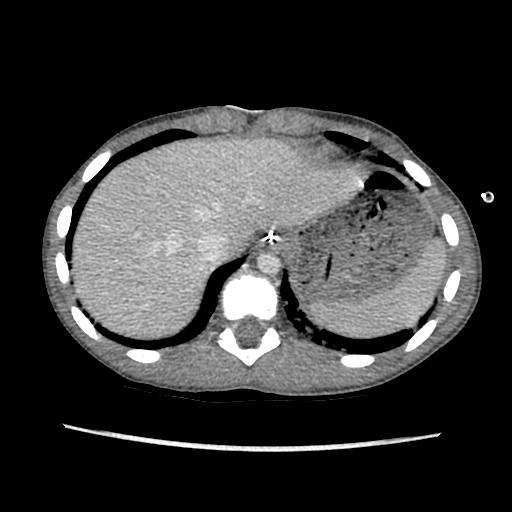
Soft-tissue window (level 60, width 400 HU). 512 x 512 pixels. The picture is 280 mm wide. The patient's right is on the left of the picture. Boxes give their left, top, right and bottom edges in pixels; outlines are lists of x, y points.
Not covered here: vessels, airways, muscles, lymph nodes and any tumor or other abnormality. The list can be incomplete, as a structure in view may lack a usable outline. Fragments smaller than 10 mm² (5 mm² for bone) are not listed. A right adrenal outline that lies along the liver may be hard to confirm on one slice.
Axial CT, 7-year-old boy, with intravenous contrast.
Structures:
Spinal canal: left=237, top=322, right=261, bottom=345
Right lung: outline (171, 129) (185, 130) (191, 133) (191, 135) (189, 137) (175, 139) (154, 146) (119, 162) (97, 183) (79, 215) (71, 238) (70, 250) (68, 252) (66, 237) (72, 221) (72, 210) (84, 186) (118, 152) (145, 138); outline (238, 259) (241, 261) (241, 264) (223, 282) (217, 294) (215, 308) (204, 328) (189, 340) (156, 349) (145, 349) (142, 347) (124, 345) (107, 337) (100, 331) (100, 328) (102, 328) (125, 338) (145, 341) (161, 340) (176, 335) (183, 330) (198, 313) (208, 280) (212, 273) (219, 267)
Left lung: outline (284, 274) (287, 275) (303, 310) (319, 326) (355, 338) (380, 336) (405, 328) (411, 329) (413, 333) (398, 348) (379, 354) (345, 353) (326, 349) (302, 339) (283, 322) (280, 314) (278, 288); outline (327, 130) (345, 132) (380, 146) (404, 167) (407, 174) (404, 180) (405, 190) (384, 210) (370, 215) (360, 197) (367, 175) (365, 168) (360, 163) (345, 157) (329, 142) (324, 136) (324, 132)
Liver: outline (199, 137) (285, 140) (316, 158) (362, 166) (365, 172) (355, 189) (331, 207) (292, 225) (258, 227) (244, 252) (211, 272) (195, 313) (178, 331) (149, 339) (113, 331) (99, 323) (85, 308) (74, 282) (73, 244) (84, 208) (100, 182) (122, 162) (170, 142)
Spleen: outline (435, 237) (442, 240) (446, 253) (441, 280) (429, 307) (411, 324) (387, 335) (360, 338) (335, 333) (311, 319) (308, 312) (310, 303) (348, 302) (374, 296) (393, 287) (415, 267)
Stomach: outline (375, 167) (398, 173) (425, 200) (432, 217) (431, 234) (425, 248) (406, 274) (379, 291) (339, 300) (305, 297) (294, 287) (288, 260) (281, 255) (259, 251) (254, 245) (256, 235) (264, 229) (287, 228) (306, 222) (345, 203) (356, 194) (368, 172)
Skeleton: left=55, top=253, right=68, bottom=282; left=57, top=206, right=71, bottom=237; outline (72, 307) (76, 307) (87, 318) (98, 336) (96, 339) (88, 335) (78, 325) (72, 315); outline (105, 152) (109, 153) (107, 161) (91, 178) (87, 181) (84, 181) (82, 178) (84, 171) (88, 165) (100, 154); left=127, top=349, right=159, bottom=363; outline (227, 328) (231, 330) (235, 342) (240, 349) (257, 349) (261, 343) (261, 339) (270, 328) (272, 328) (277, 333) (279, 343) (274, 348) (260, 355) (250, 365) (248, 365) (237, 356) (224, 349) (219, 344) (218, 342) (221, 339) (219, 336); left=223, top=275, right=276, bottom=319; left=342, top=355, right=373, bottom=367; outline (405, 160) (412, 161) (425, 172) (429, 178) (429, 185) (424, 185) (420, 183) (408, 172) (404, 165); outline (430, 320) (434, 320) (436, 322) (431, 333) (419, 345) (407, 351) (406, 348) (410, 339); left=441, top=214, right=458, bottom=245; left=443, top=271, right=460, bottom=301
Outer skin contour: outline (208, 105) (253, 109) (306, 107) (340, 112) (371, 120) (397, 135) (454, 192) (475, 230) (481, 255) (481, 288) (477, 303) (462, 329) (425, 360) (387, 383) (350, 393) (311, 397) (246, 390) (187, 393) (161, 389) (125, 379) (87, 352) (59, 320) (46, 290) (42, 242) (50, 208) (79, 168) (122, 130) (149, 118)